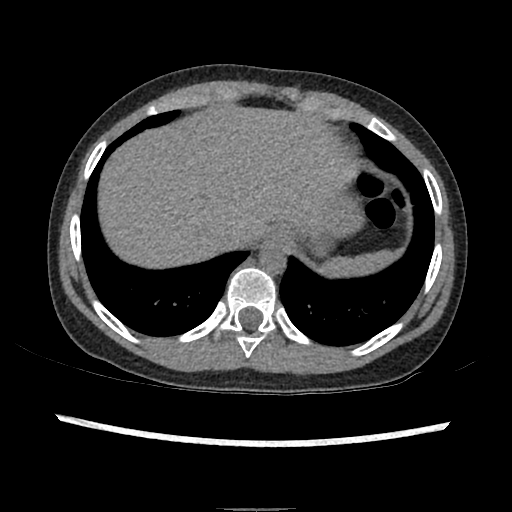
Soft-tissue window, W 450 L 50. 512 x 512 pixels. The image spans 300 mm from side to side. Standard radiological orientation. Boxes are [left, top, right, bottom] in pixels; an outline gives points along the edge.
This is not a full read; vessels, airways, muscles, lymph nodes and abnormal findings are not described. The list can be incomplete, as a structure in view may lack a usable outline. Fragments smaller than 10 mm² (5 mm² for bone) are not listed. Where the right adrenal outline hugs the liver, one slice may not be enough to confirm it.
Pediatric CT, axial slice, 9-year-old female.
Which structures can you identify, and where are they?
Right lung: outline 172,111 177,112 172,119 138,131 104,159 95,188 95,214 103,243 119,261 142,270 194,266 232,252 246,252 247,256 230,271 221,296 204,320 182,333 149,335 123,323 96,294 82,256 80,216 90,177 106,149 143,120
Liver: outline 215,107 276,109 320,119 328,125 333,137 354,156 359,171 309,223 298,224 283,219 269,221 260,237 233,244 212,257 182,265 147,267 124,260 111,248 100,223 98,192 104,166 130,139
Vertebral canal: outline 247,306 257,307 262,313 261,322 258,326 254,328 244,327 238,319 238,315 241,309
Esophagus: outline 275,223 287,224 289,226 288,234 284,237 279,238 266,237 264,234 265,228 268,225
Left lung: outline 355,125 387,141 419,173 433,209 433,248 415,298 390,325 356,343 329,345 301,331 286,312 280,296 280,283 291,257 322,280 358,280 375,276 401,260 414,235 415,205 409,189 399,175 383,169 368,156 353,128
Stomach: outline 341,193 347,193 355,200 365,223 354,234 339,239 328,254 322,257 317,256 297,237 296,231 300,226 307,226 318,219 331,201
Spleen: outline 399,248 399,254 392,261 379,269 367,273 351,276 334,276 324,273 320,270 319,267 327,259 336,256 353,257 361,254 372,254 382,250 393,251
Heart: outline 333,127 342,127 351,132 359,142 358,150 352,151 344,146 332,133 331,129
Large bowel: outline 362,171 369,172 381,178 385,182 384,193 386,195 393,186 401,188 405,195 407,206 398,212 395,223 388,229 378,230 374,228 363,212 366,200 356,191 355,186 356,178
Bone: outline 74,215 77,216 79,221 80,251 78,259 76,259 73,253 69,233 70,222; outline 101,142 105,142 105,147 91,172 87,177 85,177 84,170 88,158 95,147; outline 94,302 98,302 104,307 123,325 129,334 137,341 131,341 112,329 98,315 94,307; outline 220,302 223,303 225,307 225,313 217,325 205,335 194,340 187,342 180,340 180,338 184,334 203,323 213,313; outline 247,268 253,268 263,272 270,278 273,284 275,296 271,321 274,328 267,332 258,329 263,321 263,313 253,305 243,307 237,313 241,326 240,330 236,331 220,327 230,314 228,291 231,281 238,272; outline 262,336 262,339 247,357 238,341 238,338 258,338; outline 280,308 283,309 290,322 307,339 307,343 300,343 290,338 285,333 276,316 276,313; outline 397,324 401,324 401,327 385,343 364,354 356,355 353,353 355,349 365,344 380,332; [368, 118, 394, 139]; outline 425,170 427,170 433,176 440,191 442,203 441,210 439,213 434,208 432,199 430,197 426,185 424,178; outline 437,245 439,245 441,248 442,258 435,279 430,288 426,291 426,276 432,255
Body surface (skin): outline 209,64 303,70 360,84 407,111 441,151 455,178 463,205 467,261 461,296 451,324 435,351 414,372 378,387 334,393 259,395 179,389 131,375 93,357 71,338 61,324 50,292 47,246 52,201 68,158 98,117 127,93 164,74